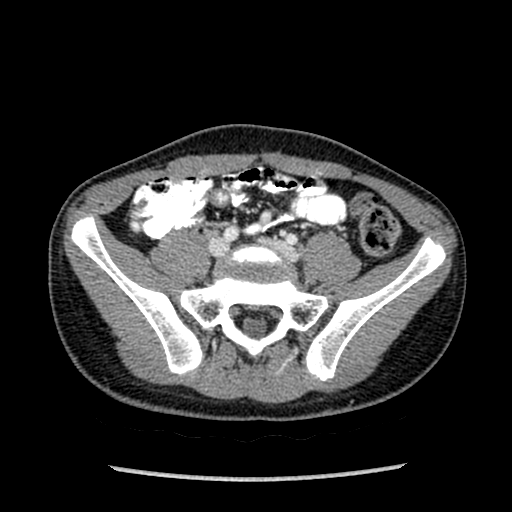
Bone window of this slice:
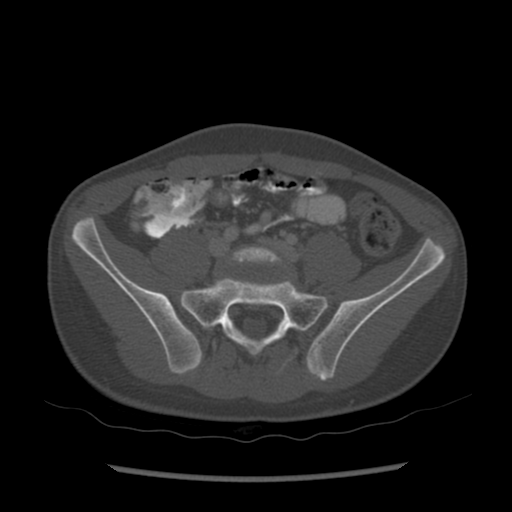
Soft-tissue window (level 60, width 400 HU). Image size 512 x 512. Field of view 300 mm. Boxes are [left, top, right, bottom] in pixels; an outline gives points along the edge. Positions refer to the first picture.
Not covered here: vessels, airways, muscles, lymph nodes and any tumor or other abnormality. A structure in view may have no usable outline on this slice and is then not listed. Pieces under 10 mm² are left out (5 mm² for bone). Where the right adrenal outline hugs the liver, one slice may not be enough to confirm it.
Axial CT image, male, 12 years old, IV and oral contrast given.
On this slice:
Large intestine at outline 163,176 212,176 214,186 205,207 205,219 230,223 221,228 200,224 192,228 173,229 158,239 151,239 140,231 134,232 126,220 133,193 144,182; [348, 190, 401, 256]. Small intestine: outline 254,166 266,166 300,181 308,176 321,178 328,185 326,193 337,194 346,203 345,220 332,225 320,225 297,218 272,225 256,235 245,235 242,228 256,222 263,210 286,210 295,194 292,189 271,193 256,186 249,186 244,190 249,195 250,202 235,207 230,203 223,207 215,207 210,203 214,189 222,185 223,173 236,173. Bones at outline 90,216 105,250 117,268 138,285 164,294 178,318 195,336 202,354 196,367 181,374 170,370 159,337 134,301 73,241 71,235 76,222; outline 226,277 259,284 288,280 299,292 324,296 328,306 307,329 291,327 281,338 252,354 228,337 219,323 205,328 180,303 184,290 207,288 with a hole 234,303 277,305 282,309 283,316 271,334 259,341 253,340 233,325 228,308; [232, 246, 280, 262]; outline 428,237 442,247 445,254 443,261 384,304 359,327 342,350 332,377 321,380 311,373 306,363 308,350 314,339 329,323 340,303 372,294 392,282 411,263. Skin surface: outline 225,124 289,128 331,138 422,186 452,214 463,239 467,267 461,317 442,356 410,388 382,403 327,417 288,422 213,421 128,405 98,390 76,369 58,336 48,293 48,244 61,206 80,184 92,176 192,132.